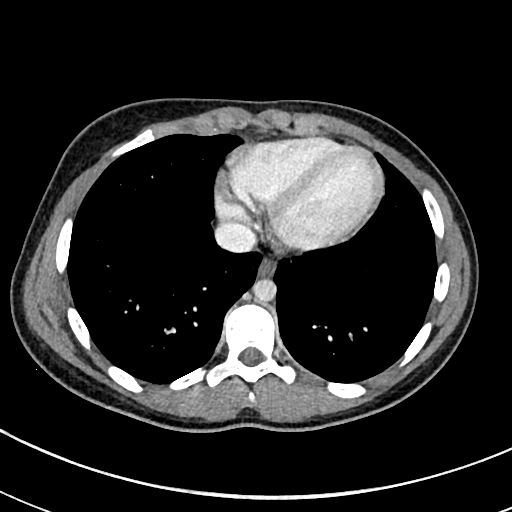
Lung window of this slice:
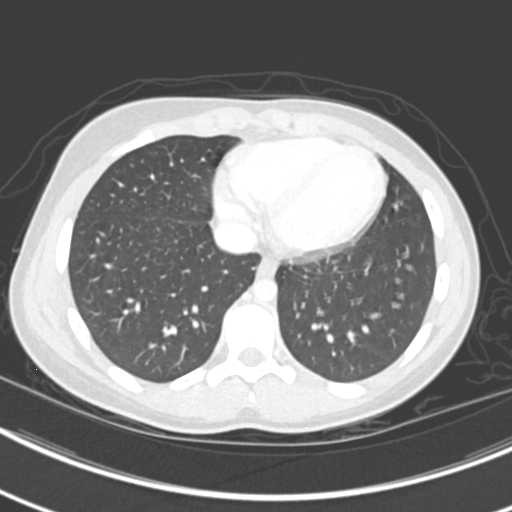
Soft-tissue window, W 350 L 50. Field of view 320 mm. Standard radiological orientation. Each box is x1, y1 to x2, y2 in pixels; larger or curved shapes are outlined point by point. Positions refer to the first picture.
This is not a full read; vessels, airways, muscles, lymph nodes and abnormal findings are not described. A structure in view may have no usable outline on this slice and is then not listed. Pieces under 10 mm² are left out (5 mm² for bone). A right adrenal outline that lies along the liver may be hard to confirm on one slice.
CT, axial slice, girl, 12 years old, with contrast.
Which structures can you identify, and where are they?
[{"structure": "right lung", "location": ["outline [177, 134, 202, 138, 226, 134, 240, 140, 224, 155, 215, 170, 211, 184, 213, 215, 209, 225, 215, 244, 221, 250, 230, 254, 255, 252, 261, 259, 252, 268, 255, 271, 253, 282, 223, 314, 221, 332, 209, 358, 170, 381, 156, 383, 119, 367, 95, 343, 74, 302, 68, 259, 78, 211, 104, 171, 127, 152] with a hole [171, 325, 177, 331, 165, 336, 163, 327]"]},
{"structure": "heart", "location": ["outline [294, 136, 339, 136, 368, 149, 383, 176, 383, 192, 375, 211, 347, 239, 312, 251, 253, 249, 235, 253, 222, 248, 215, 238, 213, 197, 214, 181, 221, 164, 234, 149, 248, 142]"]},
{"structure": "spinal canal", "location": ["outline [249, 347, 257, 348, 262, 354, 262, 359, 257, 365, 250, 366, 244, 364, 241, 361, 241, 353, 246, 348]"]},
{"structure": "esophagus", "location": ["outline [265, 257, 273, 258, 277, 261, 277, 265, 270, 278, 257, 278, 256, 276, 261, 262]"]},
{"structure": "left lung", "location": ["outline [381, 158, 414, 188, 427, 213, 435, 251, 433, 292, 420, 327, 392, 363, 364, 379, 332, 381, 305, 367, 288, 350, 280, 334, 276, 308, 278, 286, 274, 275, 284, 260, 289, 264, 297, 259, 309, 262, 329, 256, 339, 246, 355, 242, 361, 230, 374, 218, 386, 195, 388, 176]"]},
{"structure": "bones", "location": ["outline [68, 220, 71, 221, 71, 234, 69, 239, 67, 260, 63, 269, 59, 271, 56, 265, 55, 257, 57, 241, 61, 229]", "outline [71, 308, 76, 311, 87, 329, 89, 342, 88, 348, 84, 346, 77, 338, 70, 325, 68, 311]", "outline [111, 367, 118, 368, 130, 375, 141, 388, 141, 390, 135, 392, 120, 385, 109, 374, 108, 370]", "outline [147, 130, 151, 131, 151, 134, 153, 136, 152, 140, 124, 151, 122, 153, 116, 155, 113, 154, 116, 150, 135, 139]", "outline [197, 369, 201, 369, 204, 373, 199, 381, 181, 389, 173, 389, 170, 386, 177, 379]", "outline [251, 304, 259, 306, 271, 316, 274, 322, 274, 336, 270, 357, 279, 366, 290, 367, 295, 374, 293, 380, 288, 383, 273, 372, 262, 375, 254, 382, 247, 381, 240, 375, 231, 374, 214, 386, 210, 386, 207, 375, 228, 358, 229, 347, 225, 335, 225, 321, 235, 309] with a hole [247, 346, 256, 347, 268, 358, 256, 366, 245, 366, 237, 359, 237, 356]", "outline [330, 383, 356, 384, 362, 387, 364, 389, 364, 392, 358, 396, 351, 398, 340, 397, 332, 393, 328, 389, 328, 385]", "outline [428, 323, 430, 325, 430, 330, 423, 345, 410, 360, 402, 365, 401, 364, 405, 358, 405, 353, 407, 349, 420, 330]", "outline [425, 191, 428, 191, 431, 194, 441, 212, 443, 220, 443, 234, 441, 236, 439, 236, 435, 232, 432, 226, 432, 222, 424, 203, 423, 194]", "outline [442, 264, 445, 264, 448, 268, 449, 283, 445, 296, 443, 299, 439, 300, 434, 295, 434, 287, 438, 270]"]},
{"structure": "skin surface", "location": ["outline [157, 98, 330, 102, 376, 116, 415, 144, 455, 192, 469, 221, 477, 250, 479, 280, 475, 306, 461, 341, 445, 364, 418, 390, 383, 411, 308, 431, 238, 427, 193, 433, 166, 429, 96, 405, 53, 379, 29, 354, 12, 320, 10, 287, 26, 234, 56, 166, 72, 140, 88, 124, 110, 110]"]}]